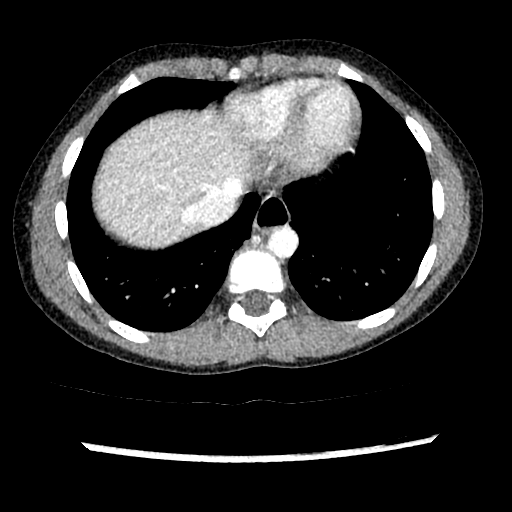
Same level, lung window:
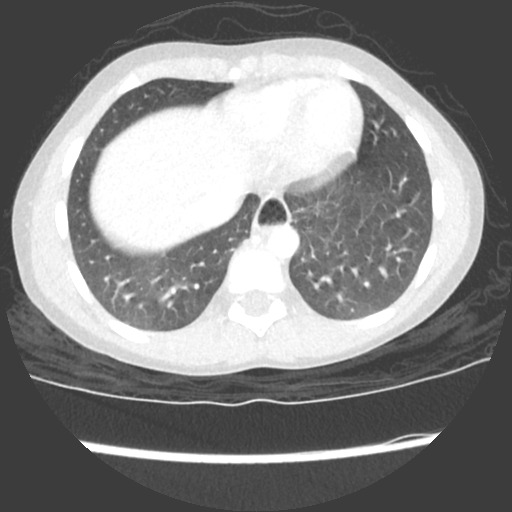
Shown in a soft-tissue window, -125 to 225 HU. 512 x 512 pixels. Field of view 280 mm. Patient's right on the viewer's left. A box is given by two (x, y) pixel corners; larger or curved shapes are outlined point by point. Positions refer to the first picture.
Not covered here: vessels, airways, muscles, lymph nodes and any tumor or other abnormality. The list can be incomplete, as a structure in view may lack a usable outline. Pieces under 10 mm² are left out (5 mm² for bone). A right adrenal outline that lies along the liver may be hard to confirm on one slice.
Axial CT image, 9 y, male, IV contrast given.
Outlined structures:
[{"structure": "spinal canal", "location": ["outline (253, 289) (258, 289) (266, 292) (269, 298) (269, 307) (267, 311) (261, 315) (248, 314) (244, 310) (242, 305) (242, 295) (245, 292)"]},
{"structure": "right lung", "location": ["outline (157, 78) (228, 82) (231, 87) (204, 105) (168, 107) (150, 113) (126, 127) (101, 150) (89, 184) (89, 209) (104, 237) (114, 248) (130, 254) (163, 255) (167, 250) (227, 222) (240, 209) (247, 195) (254, 194) (259, 199) (249, 236) (230, 250) (232, 253) (225, 276) (205, 308) (190, 323) (168, 331) (135, 327) (115, 317) (102, 305) (90, 290) (76, 262) (68, 229) (70, 179) (86, 139) (104, 113) (123, 94) with a hole (177, 284) (188, 287) (185, 290) (178, 288) (175, 294) (162, 302) (160, 298)"], "area": "52.6 cm²"},
{"structure": "left lung", "location": ["outline (352, 81) (368, 86) (392, 108) (419, 145) (431, 182) (431, 234) (413, 278) (392, 303) (362, 317) (333, 319) (315, 311) (290, 278) (288, 265) (300, 246) (300, 236) (291, 225) (292, 214) (284, 195) (290, 188) (303, 192) (332, 183) (356, 158) (364, 115)"], "area": "63.8 cm²"},
{"structure": "heart", "location": ["outline (308, 72) (337, 76) (350, 87) (361, 114) (357, 144) (351, 152) (339, 155) (313, 175) (280, 185) (268, 184) (262, 179) (258, 158) (225, 121) (221, 105) (228, 94) (250, 80)"], "area": "34.5 cm²"},
{"structure": "esophagus", "location": ["outline (273, 193) (283, 200) (288, 211) (289, 221) (276, 231) (265, 237) (261, 237) (253, 232) (252, 223) (263, 199) (269, 194)"], "area": "3.5 cm²"},
{"structure": "liver", "location": ["outline (207, 108) (219, 113) (234, 137) (256, 160) (258, 186) (240, 196) (236, 210) (227, 219) (169, 245) (142, 248) (112, 237) (100, 225) (92, 206) (94, 176) (108, 146) (130, 128) (158, 114)"], "area": "51.2 cm²"},
{"structure": "bones", "location": ["outline (59, 202) (62, 202) (64, 204) (66, 211) (67, 232) (64, 237) (62, 237) (59, 234) (55, 223) (54, 212) (55, 207)", "outline (78, 138) (82, 138) (79, 153) (69, 173) (64, 175) (62, 172) (63, 160) (71, 144)", "outline (68, 262) (72, 262) (79, 271) (88, 290) (90, 301) (86, 300) (74, 285) (69, 275) (67, 267)", "outline (111, 320) (120, 322) (140, 331) (147, 337) (148, 340) (145, 342) (134, 342) (125, 338) (112, 329) (109, 325) (109, 322)", "(118, 74)-(139, 92)", "outline (277, 299) (283, 303) (286, 312) (283, 316) (274, 320) (261, 336) (259, 336) (249, 327) (246, 327) (243, 324) (234, 321) (228, 315) (229, 309) (234, 303) (236, 303) (243, 309) (246, 315) (258, 317) (266, 314) (269, 311) (271, 304)", "(230, 68)-(239, 78)", "outline (251, 250) (268, 253) (273, 256) (278, 263) (281, 282) (283, 285) (281, 290) (266, 291) (252, 288) (242, 292) (231, 291) (230, 286) (232, 282) (230, 279) (230, 272) (234, 260) (240, 254)", "(338, 64)-(361, 80)", "outline (387, 309) (393, 309) (394, 313) (388, 320) (382, 324) (372, 328) (361, 328) (358, 326) (358, 323) (364, 318)", "outline (407, 117) (414, 119) (423, 128) (430, 141) (429, 151) (426, 151) (418, 142) (406, 122)", "outline (432, 245) (435, 245) (436, 247) (436, 256) (424, 280) (417, 286) (416, 281) (420, 264) (429, 247)", "outline (436, 180) (440, 183) (444, 193) (444, 210) (441, 217) (439, 218) (434, 213) (432, 203) (432, 188) (433, 183)"]},
{"structure": "skin surface", "location": ["outline (302, 38) (346, 44) (383, 63) (437, 111) (469, 152) (481, 183) (481, 231) (469, 267) (445, 300) (409, 329) (351, 357) (308, 367) (252, 367) (201, 375) (165, 371) (117, 359) (80, 343) (52, 322) (29, 296) (22, 281) (14, 245) (14, 207) (32, 161) (83, 90) (111, 63) (148, 46) (170, 43) (237, 46)"]}]